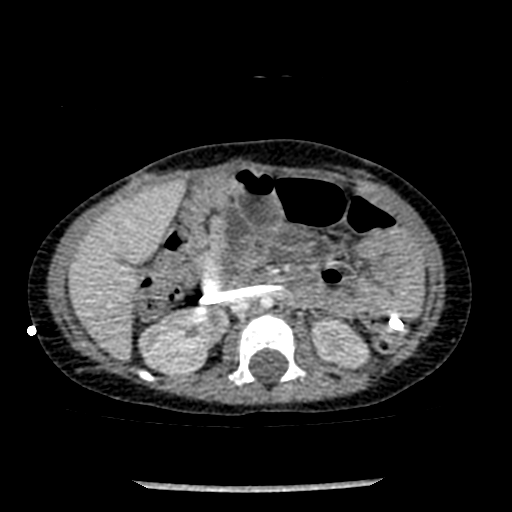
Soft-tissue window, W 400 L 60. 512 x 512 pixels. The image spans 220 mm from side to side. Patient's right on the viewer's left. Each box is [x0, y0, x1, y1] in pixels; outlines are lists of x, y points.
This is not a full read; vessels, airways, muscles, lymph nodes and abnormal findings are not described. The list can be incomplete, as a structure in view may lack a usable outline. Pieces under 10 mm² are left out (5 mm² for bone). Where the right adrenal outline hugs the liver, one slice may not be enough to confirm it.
CT, axial slice, girl, younger than 2 years, with intravenous and oral contrast.
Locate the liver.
Outline 179,179 185,180 187,185 171,221 154,252 134,268 131,354 123,361 100,346 80,323 69,295 70,264 93,223 108,208 132,194; 19.8 cm².
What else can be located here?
Spinal canal: [248, 348, 287, 384]
Duodenum: [185, 280, 307, 307]; 4.1 cm²
Small intestine: outline 239,166 331,178 359,188 391,208 417,241 426,263 423,310 410,333 404,338 386,332 372,333 346,318 314,316 306,309 309,289 298,281 202,279 192,251 192,241 200,225 231,197 234,179 230,168; 47.8 cm²
Large intestine: outline 219,168 228,170 231,188 226,201 201,220 191,239 190,250 199,274 197,283 170,312 150,322 140,321 135,312 138,270 154,255 164,239 184,199 189,178; [371, 334, 400, 354]; 12.4 cm²
Right kidney: outline 207,305 222,309 227,314 230,324 208,351 204,366 190,373 170,376 146,364 140,354 138,341 150,325 175,312; 8.3 cm²
Left kidney: [309, 318, 371, 369]; 4.2 cm²
Bones: [139, 371, 153, 380]; outline 264,315 279,318 289,327 293,337 293,362 304,374 282,381 281,379 289,367 289,361 279,350 266,346 257,350 249,358 247,368 253,380 237,384 229,376 240,365 239,347 242,332 252,320
Skin surface: outline 266,139 317,142 383,166 421,192 447,220 465,254 471,301 463,333 444,362 407,389 367,407 332,413 268,413 238,417 190,415 119,401 87,389 63,373 36,339 28,310 30,269 49,232 91,195 160,158 207,144